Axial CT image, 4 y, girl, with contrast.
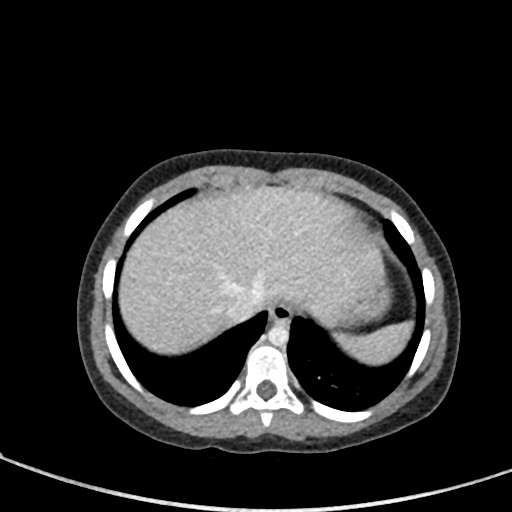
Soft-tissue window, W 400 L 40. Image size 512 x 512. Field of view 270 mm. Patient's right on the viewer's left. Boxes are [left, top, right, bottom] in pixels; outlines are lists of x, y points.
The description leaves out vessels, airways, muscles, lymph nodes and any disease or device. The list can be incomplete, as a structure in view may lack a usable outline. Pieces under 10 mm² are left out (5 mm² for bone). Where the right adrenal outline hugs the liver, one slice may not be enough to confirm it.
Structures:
- Right lung: outline 259,314 265,316 263,330 247,350 235,378 218,397 196,405 175,403 151,391 130,368 116,334 117,317 123,335 137,354 158,364 177,365 191,360 215,340; outline 186,192 189,192 187,196 167,206 147,222 145,222 153,213 170,200
- Liver: outline 262,187 306,190 344,207 379,249 384,264 382,277 348,304 333,328 326,327 305,308 280,297 273,298 256,312 251,302 238,300 225,311 232,325 189,351 161,353 142,344 129,331 119,298 122,270 137,238 154,221 186,200 222,197
- Vertebral canal: [256, 380, 276, 399]
- Esophagus: [269, 301, 292, 323]
- Left lung: outline 386,222 395,227 408,245 421,276 421,334 407,371 388,394 362,409 338,409 311,396 292,371 287,350 291,325 298,317 311,321 340,355 364,368 383,367 402,354 416,329 418,303 407,267 399,259 393,261 390,258 393,250 386,238
- Spleen: outline 410,320 413,322 413,326 407,342 393,357 382,363 366,363 361,361 345,350 332,335 334,332 339,332 351,336 363,336 385,326
- Stomach: outline 386,275 391,286 392,298 385,315 377,321 364,325 339,325 339,322 349,305 375,287 383,280
- Bone: [102, 260, 115, 297]; outline 106,326 110,327 123,359 138,384 140,390 133,386 125,378 112,357 106,341; outline 149,200 152,201 151,207 131,232 126,235 124,230 130,216 138,207; outline 236,381 239,383 239,387 223,407 215,411 203,414 196,414 191,412 191,410 194,408 212,402 223,396; outline 262,346 274,348 282,355 285,364 287,386 303,407 299,413 286,407 277,409 248,407 236,414 230,409 246,387 248,360 251,353 with a hole 266,378 276,385 277,393 265,402 255,392 256,386; [261, 413, 271, 425]; outline 314,402 343,412 368,412 369,415 363,419 353,422 338,421 330,419 317,412 314,407; [392, 212, 413, 243]; [410, 330, 430, 374]; [422, 269, 434, 302]
- Body surface (skin): outline 212,149 314,152 348,158 382,172 414,200 447,251 459,298 456,364 449,387 433,411 403,429 337,451 235,454 161,443 135,430 105,406 86,373 77,335 78,288 88,250 112,208 141,174 168,158